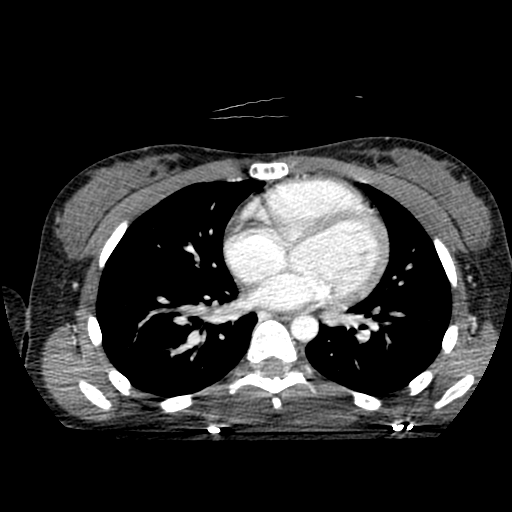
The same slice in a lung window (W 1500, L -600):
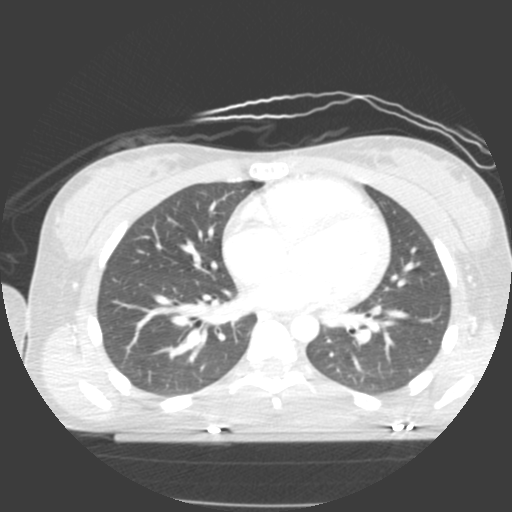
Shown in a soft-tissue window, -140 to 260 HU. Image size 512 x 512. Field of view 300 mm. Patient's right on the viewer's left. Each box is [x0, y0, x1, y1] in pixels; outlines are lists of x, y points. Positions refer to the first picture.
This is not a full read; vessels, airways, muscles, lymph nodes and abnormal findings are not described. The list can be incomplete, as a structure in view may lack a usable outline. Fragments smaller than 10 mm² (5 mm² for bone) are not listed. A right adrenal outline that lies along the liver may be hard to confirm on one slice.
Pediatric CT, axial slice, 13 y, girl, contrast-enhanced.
Outlined structures:
| Label | Position |
|---|---|
| Right breast | outline 171,152 177,152 182,158 182,164 177,170 116,202 100,219 76,260 69,259 62,252 54,236 55,216 92,168 110,161; 18.9 cm² |
| Right lung | outline 245,180 255,180 261,186 236,205 221,236 221,256 236,293 232,296 224,289 230,298 227,301 213,299 204,293 196,303 176,303 158,294 154,297 159,306 146,310 147,313 136,324 131,341 136,341 140,328 153,316 170,314 175,325 187,326 189,331 178,345 162,350 171,359 190,350 187,360 192,362 206,342 208,327 217,328 227,322 233,326 244,316 254,314 256,319 245,351 217,380 189,393 162,395 137,387 112,362 104,347 97,304 106,263 127,230 169,196 194,184 with a hole 188,240 200,254 200,269 193,264 192,256 181,248; 71.7 cm² |
| Heart | outline 315,175 345,180 376,207 388,238 388,257 381,277 368,295 342,312 326,307 292,312 238,307 235,302 240,295 239,289 223,254 224,235 230,220 248,197 261,194 284,179 304,180; 63.0 cm² |
| Spinal canal | [258, 356, 286, 377] |
| Esophagus | [273, 312, 292, 322] |
| Left lung | outline 365,186 395,201 421,227 443,269 451,301 447,326 431,361 404,385 381,393 359,391 331,379 319,371 306,354 306,347 321,328 351,330 359,346 382,330 387,353 393,342 386,328 394,323 394,318 408,315 399,309 386,309 387,319 381,319 383,310 378,303 366,312 353,309 374,291 390,263 388,227 with a hole 409,261 414,266 404,272 403,267 with a hole 395,273 406,280 400,287 390,279; 44.8 cm² |
| Left breast | outline 378,145 415,148 462,171 486,202 491,215 492,235 487,247 478,252 470,250 436,198 412,181 365,162 362,150; 18.3 cm² |
| Bones | outline 81,380 95,387 101,392 110,404 107,409 104,409 96,405 87,398 79,386; [87, 316, 101, 345]; outline 123,222 126,223 126,227 123,234 105,260 103,265 100,266 99,257 105,243 116,228; outline 113,369 124,376 129,382 129,392 127,394 122,393 111,382 109,378 109,373; [161, 395, 191, 412]; outline 257,371 260,372 260,375 262,377 268,377 270,379 273,379 276,376 280,379 283,379 287,371 289,373 300,372 306,383 295,383 275,393 271,393 263,388 252,384 242,385 238,387 233,393 230,392 230,386 232,384 248,374 255,373; [248, 319, 296, 363]; [250, 162, 288, 179]; [272, 398, 280, 407]; [353, 392, 379, 409]; outline 426,371 430,372 432,375 430,381 424,388 412,395 411,388 409,386 410,382; outline 436,239 443,244 452,259 456,272 455,285 453,285 449,279 438,255 435,246; outline 468,374 473,376 473,382 471,385 460,396 452,399 440,407 436,407 435,405 443,397 445,393; [442, 326, 457, 353] |
| Skin surface | outline 366,136 410,138 452,154 485,183 503,219 511,253 510,289 505,314 483,373 463,406 444,427 418,428 399,420 388,428 72,428 56,416 34,384 18,350 6,314 4,291 11,288 23,295 29,290 44,220 53,200 70,179 107,156 153,144 189,144 258,153 296,150 |